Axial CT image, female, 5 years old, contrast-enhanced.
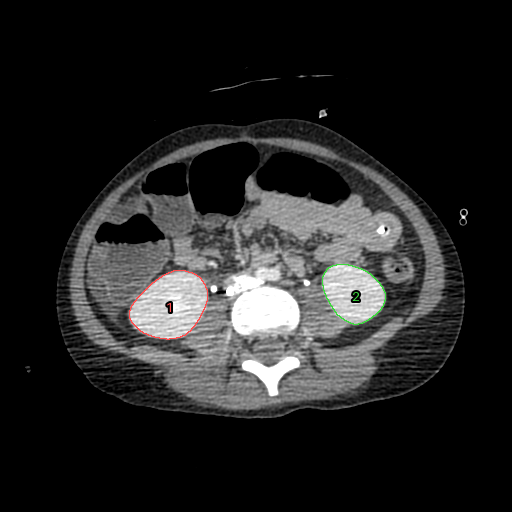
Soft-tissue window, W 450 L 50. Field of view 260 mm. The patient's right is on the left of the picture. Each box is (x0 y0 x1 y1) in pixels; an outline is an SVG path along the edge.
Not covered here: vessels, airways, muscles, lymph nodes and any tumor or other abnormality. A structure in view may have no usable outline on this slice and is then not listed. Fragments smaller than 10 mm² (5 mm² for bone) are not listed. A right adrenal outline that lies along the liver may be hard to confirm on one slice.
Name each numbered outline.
1: right kidney
2: left kidney
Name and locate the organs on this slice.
Large bowel: outline M238 139L292 148L342 166L351 179L350 197L343 203L331 205L254 187L245 209L231 222L218 228H195L173 235L168 242V254L160 267L118 313L108 311L90 293L85 275L88 249L98 228L136 181L152 168Z; outline M393 250L404 253L412 263L413 275L411 279L408 281L395 283L390 281L384 273V260L386 256Z
Right kidney: outline M173 270H185L201 278L207 289L205 307L195 325L185 335L166 339L143 333L131 322L130 307L152 282Z
Small bowel: outline M185 234L192 235L193 244L195 248L200 253L216 260L219 266L215 269H202L174 265L171 262L173 240L175 237Z; outline M258 190L327 208L342 207L359 195L372 210H386L398 217L403 233L393 247L368 250L364 261L320 259L317 248L321 242L333 237L329 234L298 236L266 226L246 236L239 230L257 201Z; outline M255 246H261L269 249H275L286 246L294 250L302 257L307 267V272L303 275H294L286 269L276 265H249L247 254Z
Left kidney: outline M336 264H348L361 268L370 273L382 286L385 292L383 306L368 320L358 324L350 323L337 315L330 305L323 290L322 276L328 267Z
Bone: outline M260 285L276 288L291 296L295 301L296 309L299 311V319L295 327L290 329L287 324H282L269 328L268 331L253 330L246 334H242L234 328L231 324V312L234 303L244 292H250L253 288Z; outline M287 356L297 358L299 361V365L288 370L281 376L277 383V394L275 395L269 394L266 385L258 376L250 371L243 369L242 367V363L245 360L249 359H252L266 367H271Z
Body surface (skin): outline M278 118L315 122L344 136L408 184L443 223L459 258L464 293L463 318L449 356L432 377L395 397L340 409H303L259 419L143 407L99 389L68 352L56 309L58 270L76 224L98 193L131 160L161 138L202 124L238 126Z